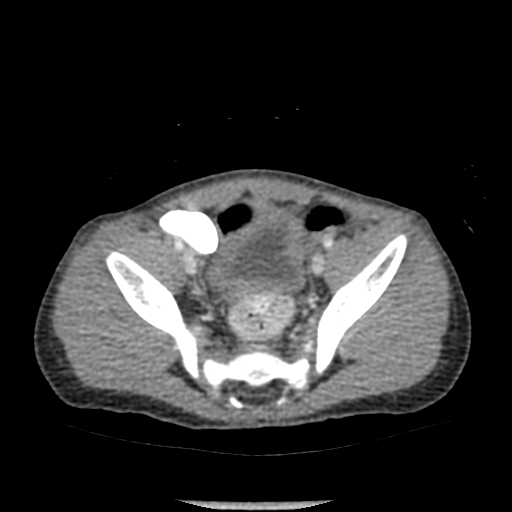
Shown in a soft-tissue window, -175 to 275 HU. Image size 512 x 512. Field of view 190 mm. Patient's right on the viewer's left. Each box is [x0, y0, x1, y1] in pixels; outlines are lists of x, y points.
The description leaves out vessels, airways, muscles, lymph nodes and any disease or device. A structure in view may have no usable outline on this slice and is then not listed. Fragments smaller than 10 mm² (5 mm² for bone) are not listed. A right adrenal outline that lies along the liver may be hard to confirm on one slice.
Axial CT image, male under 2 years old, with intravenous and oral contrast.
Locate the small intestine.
At [159, 208, 218, 254]; [301, 203, 346, 241].
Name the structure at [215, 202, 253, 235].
Large intestine.
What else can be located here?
- Urinary bladder: outline 282,216 296,216 301,224 304,278 299,289 236,290 218,288 210,283 210,266 228,241 258,222
- Rectum: outline 264,293 288,294 293,297 295,311 291,323 280,334 269,339 245,340 240,338 232,331 227,320 230,305 244,296
- Bones: outline 112,252 123,254 132,260 171,293 184,328 197,341 197,377 194,377 185,367 181,351 175,348 178,344 176,339 149,323 129,304 106,261; [204, 352, 309, 388]; outline 399,235 405,238 406,244 391,280 376,301 344,332 329,363 318,372 316,369 317,328 324,311 336,292 369,265
- Skin surface: outline 242,169 280,170 312,177 403,205 429,224 457,273 470,316 470,344 465,364 455,383 441,398 427,407 403,414 359,415 287,427 197,430 134,414 78,407 53,390 36,357 35,323 52,274 79,230 98,216 132,206 183,182